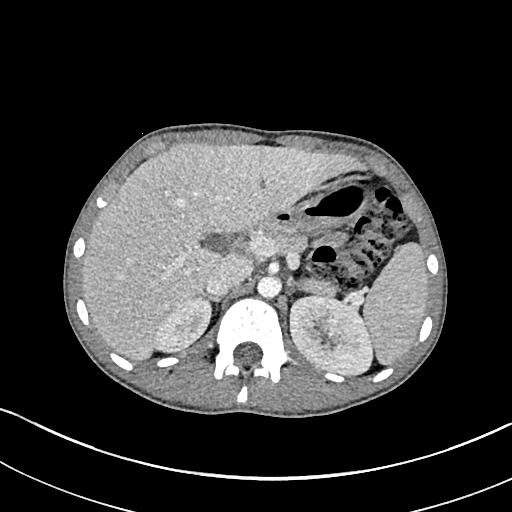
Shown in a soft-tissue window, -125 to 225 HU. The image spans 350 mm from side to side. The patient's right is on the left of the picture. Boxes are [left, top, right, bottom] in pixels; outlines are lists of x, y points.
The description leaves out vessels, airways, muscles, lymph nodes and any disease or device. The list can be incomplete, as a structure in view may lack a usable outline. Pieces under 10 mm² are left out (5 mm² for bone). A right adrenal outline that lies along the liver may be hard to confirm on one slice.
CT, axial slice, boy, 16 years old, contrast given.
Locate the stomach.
Outline 355,181 363,183 368,189 369,199 363,209 349,221 335,229 324,232 303,233 296,228 291,214 291,208 294,204 320,192.
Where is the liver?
Outline 176,143 250,144 341,154 359,159 367,169 346,171 314,185 292,203 269,213 249,229 235,232 206,230 199,244 220,261 210,272 205,290 170,308 155,325 151,355 144,360 132,360 117,353 104,341 90,316 82,283 84,252 94,220 113,200 125,180 140,165.
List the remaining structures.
- Right kidney: [155, 298, 210, 352]
- Gallbladder: [203, 230, 232, 258]
- Spinal canal: [234, 341, 262, 366]
- Duodenum: [262, 208, 296, 240]
- Pancreas: [275, 234, 307, 255]; [299, 277, 336, 296]
- Left kidney: outline 310,296 339,300 359,314 372,349 372,361 365,371 356,375 327,371 307,360 296,348 290,335 290,310 297,299
- Large intestine: outline 379,184 388,185 397,194 412,227 405,236 393,243 390,255 358,289 343,295 333,284 307,274 303,262 318,245 327,244 335,248 348,240 351,224 367,207 372,191
- Small intestine: outline 338,231 343,231 347,234 347,239 343,243 334,246 327,242 321,242 311,247 309,246 314,239 324,234
- Spleen: outline 408,242 416,243 423,255 427,302 411,347 399,360 385,365 378,360 362,310 377,277
- Skeleton: [74, 238, 84, 256]; [76, 300, 88, 324]; [97, 198, 106, 207]; [111, 353, 132, 370]; [158, 357, 177, 366]; outline 245,299 264,302 273,309 277,316 283,350 287,359 279,367 279,379 276,382 272,381 269,373 267,377 255,375 255,370 263,367 261,364 263,351 256,342 251,340 243,341 233,349 233,365 238,369 236,374 227,374 224,370 220,378 214,375 216,358 220,352 217,337 221,321 235,303; [237, 387, 247, 402]; [325, 373, 343, 382]; [373, 368, 392, 381]; [419, 317, 432, 341]; [427, 255, 437, 273]
- Outer skin contour: outline 203,123 235,124 260,130 316,130 353,136 383,149 408,174 427,204 439,235 447,272 447,301 435,345 402,383 370,401 324,415 207,414 174,409 146,399 112,379 90,358 72,329 64,302 64,261 76,219 98,182 137,140 160,128